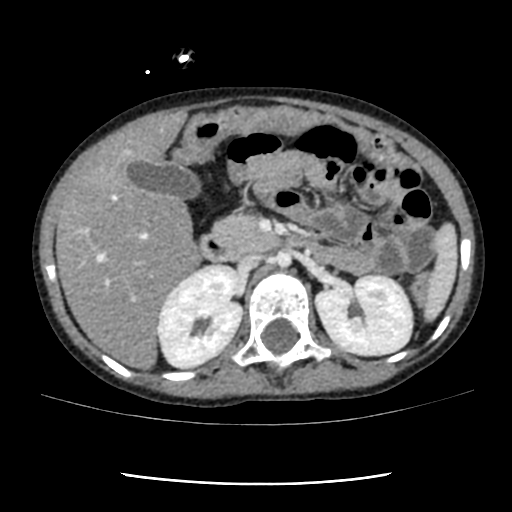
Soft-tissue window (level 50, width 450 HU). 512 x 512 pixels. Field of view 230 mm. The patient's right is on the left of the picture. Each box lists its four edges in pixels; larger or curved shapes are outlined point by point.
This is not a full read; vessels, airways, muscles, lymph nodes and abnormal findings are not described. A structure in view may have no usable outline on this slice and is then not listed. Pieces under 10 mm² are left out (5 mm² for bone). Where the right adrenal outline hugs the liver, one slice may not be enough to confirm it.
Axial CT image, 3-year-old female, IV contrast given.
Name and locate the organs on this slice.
[{"structure": "liver", "location": ["outline (179, 110) (185, 111) (187, 117) (165, 151) (164, 158) (158, 161) (133, 157) (122, 168) (127, 181) (138, 191) (177, 200) (186, 206) (199, 256) (199, 265) (162, 300) (155, 323) (156, 360) (151, 368) (139, 369) (94, 344) (74, 316) (58, 268) (57, 223) (72, 183) (97, 150) (128, 128)"]},
{"structure": "gallbladder", "location": ["left=125, top=159, right=201, bottom=199"]},
{"structure": "right kidney", "location": ["outline (214, 264) (231, 266) (239, 274) (230, 300) (240, 303) (243, 309) (241, 322) (232, 340) (214, 358) (192, 369) (174, 367) (164, 358) (158, 340) (162, 307) (180, 283) (200, 268)"]},
{"structure": "large intestine", "location": ["outline (233, 104) (254, 107) (287, 105) (333, 112) (349, 124) (388, 137) (412, 163) (391, 166) (366, 157) (360, 151) (356, 136) (330, 121) (308, 125) (297, 135) (265, 131) (230, 135) (215, 146) (213, 158) (204, 165) (187, 166) (172, 159) (171, 151) (193, 115)", "left=410, top=271, right=431, bottom=306"]},
{"structure": "duodenum", "location": ["left=199, top=234, right=235, bottom=262", "outline (288, 236) (297, 236) (317, 242) (327, 247) (345, 247) (355, 250) (372, 258) (375, 266) (370, 272) (357, 275) (332, 263) (320, 264) (313, 259) (314, 254) (307, 246) (286, 244) (285, 239)"]},
{"structure": "pancreas", "location": ["outline (229, 215) (239, 217) (255, 216) (258, 221) (259, 231) (262, 234) (272, 234) (279, 237) (283, 242) (283, 246) (279, 249) (270, 251) (252, 252) (237, 261) (237, 250) (232, 238) (227, 233) (212, 231) (212, 226) (217, 220)"]},
{"structure": "small intestine", "location": ["outline (321, 123) (333, 124) (350, 132) (359, 152) (376, 164) (391, 168) (407, 168) (415, 164) (420, 167) (420, 183) (433, 204) (430, 224) (434, 229) (434, 256) (423, 268) (414, 273) (375, 271) (376, 260) (365, 251) (262, 204) (252, 193) (255, 182) (252, 177) (241, 187) (230, 182) (225, 150) (234, 138) (251, 133) (275, 134) (287, 151) (294, 147) (293, 141) (306, 128) with a hole (344, 167) (348, 168) (353, 188) (362, 200) (376, 206) (389, 203) (389, 207) (378, 214) (367, 214) (349, 202) (339, 203) (337, 177) with a hole (304, 179) (326, 198) (324, 208) (311, 209) (304, 195) (291, 189) (301, 185)"]},
{"structure": "spinal canal", "location": ["left=261, top=319, right=295, bottom=354"]},
{"structure": "left kidney", "location": ["outline (373, 274) (392, 278) (404, 290) (413, 311) (413, 328) (409, 341) (394, 353) (357, 355) (344, 351) (333, 342) (322, 324) (314, 298) (322, 290) (336, 290) (354, 299) (354, 283) (363, 276)"]},
{"structure": "spleen", "location": ["outline (445, 222) (452, 222) (455, 226) (457, 270) (453, 286) (441, 313) (434, 321) (427, 323) (424, 321) (423, 314) (437, 256) (434, 237) (440, 226)"]},
{"structure": "skeleton", "location": ["left=102, top=356, right=130, bottom=376", "left=164, top=372, right=193, bottom=380", "outline (280, 273) (291, 276) (305, 289) (308, 308) (307, 325) (311, 338) (318, 346) (329, 349) (330, 354) (321, 359) (311, 354) (284, 366) (273, 360) (240, 365) (233, 356) (250, 337) (251, 296) (262, 280) with a hole (275, 316) (292, 318) (300, 331) (300, 340) (283, 357) (273, 357) (260, 341) (261, 330) (266, 322)", "left=388, top=352, right=405, bottom=362", "left=433, top=316, right=449, bottom=338", "left=461, top=239, right=470, bottom=269"]},
{"structure": "outer skin contour", "location": ["outline (218, 87) (307, 88) (357, 98) (414, 127) (451, 161) (467, 185) (477, 209) (483, 236) (484, 264) (481, 292) (474, 313) (457, 340) (439, 358) (398, 385) (366, 397) (255, 401) (203, 408) (158, 403) (119, 389) (88, 370) (63, 345) (43, 309) (32, 259) (36, 217) (53, 177) (90, 134) (122, 112) (167, 94)"]}]